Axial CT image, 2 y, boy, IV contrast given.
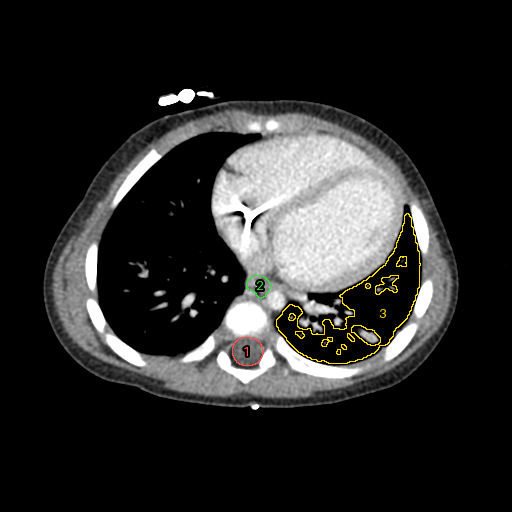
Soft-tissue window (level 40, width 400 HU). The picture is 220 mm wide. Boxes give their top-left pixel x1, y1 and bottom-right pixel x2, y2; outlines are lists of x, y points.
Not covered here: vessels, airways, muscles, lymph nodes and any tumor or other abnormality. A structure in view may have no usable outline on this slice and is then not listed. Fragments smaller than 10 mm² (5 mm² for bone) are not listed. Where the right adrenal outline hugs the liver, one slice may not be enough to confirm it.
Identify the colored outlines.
1: spinal canal
2: esophagus
3: left lung
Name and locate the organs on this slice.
- Spinal canal: outline [241, 337, 251, 337, 260, 342, 263, 353, 260, 360, 257, 363, 252, 365, 242, 365, 236, 362, 234, 359, 232, 355, 232, 347, 234, 342]
- Right lung: outline [216, 132, 254, 136, 223, 160, 215, 172, 209, 193, 209, 212, 215, 233, 238, 266, 238, 269, 222, 273, 218, 279, 222, 284, 228, 284, 231, 277, 241, 279, 243, 288, 231, 296, 217, 325, 196, 345, 183, 347, 174, 353, 141, 351, 114, 330, 100, 304, 98, 253, 104, 231, 126, 195, 155, 164, 177, 146, 197, 136] with a hole [135, 256, 140, 261, 147, 261, 151, 276, 148, 280, 138, 278, 135, 273, 139, 269, 126, 263] with a hole [210, 262, 218, 276, 209, 276, 205, 280, 205, 265] with a hole [161, 288, 174, 298, 171, 305, 163, 310, 146, 312, 146, 308, 159, 300, 150, 294] with a hole [194, 289, 202, 293, 199, 297, 205, 302, 195, 304, 200, 313, 194, 320, 183, 317, 169, 326, 167, 321, 179, 300]
- Left lung: outline [406, 213, 411, 217, 419, 251, 419, 287, 407, 318, 395, 329, 389, 342, 380, 345, 374, 353, 347, 363, 317, 361, 298, 352, 276, 326, 276, 319, 282, 311, 289, 304, 298, 306, 302, 313, 297, 325, 303, 329, 310, 328, 313, 334, 324, 333, 324, 319, 329, 319, 334, 328, 345, 328, 345, 318, 353, 316, 354, 311, 342, 303, 339, 295, 385, 264, 396, 246] with a hole [391, 275, 398, 276, 392, 282, 397, 290, 385, 288, 377, 294, 375, 287, 384, 283, 383, 277] with a hole [354, 325, 373, 330, 380, 341, 368, 344, 351, 331]
- Heart: outline [286, 134, 324, 134, 346, 140, 375, 159, 403, 193, 401, 223, 388, 254, 371, 272, 349, 285, 331, 291, 306, 291, 286, 285, 270, 273, 248, 269, 216, 227, 212, 191, 225, 161, 243, 146]
- Esophagus: x1=246 y1=275 x2=270 y2=298
- Bones: x1=85 y1=245 x2=96 y2=289; x1=87 y1=299 x2=105 y2=331; x1=106 y1=334 x2=144 y2=365; outline [152, 150, 154, 150, 160, 156, 159, 158, 147, 168, 124, 195, 114, 204, 116, 194, 126, 178]; x1=183 y1=336 x2=214 y2=361; outline [267, 350, 271, 352, 274, 359, 274, 363, 262, 373, 245, 383, 233, 374, 223, 369, 217, 361, 218, 355, 221, 352, 224, 352, 227, 355, 230, 365, 233, 368, 244, 370, 257, 370, 260, 368, 260, 361]; outline [241, 303, 255, 304, 265, 314, 266, 323, 258, 331, 241, 335, 235, 333, 232, 329, 228, 327, 226, 323, 226, 317, 229, 311, 237, 304]; x1=252 y1=119 x2=275 y2=133; outline [280, 337, 294, 352, 307, 360, 331, 367, 357, 369, 357, 371, 349, 376, 342, 378, 328, 378, 322, 376, 315, 376, 294, 369, 290, 365, 287, 358, 277, 349, 277, 340]; x1=385 y1=324 x2=416 y2=359; x1=412 y1=205 x2=428 y2=252; x1=415 y1=280 x2=432 y2=317
- Skin surface: outline [230, 100, 302, 100, 340, 108, 383, 131, 417, 168, 453, 251, 457, 299, 451, 320, 439, 342, 425, 360, 402, 380, 372, 393, 322, 405, 263, 408, 257, 404, 250, 407, 206, 405, 161, 397, 99, 377, 79, 364, 57, 338, 44, 302, 45, 268, 60, 231, 98, 171, 131, 135, 149, 122]